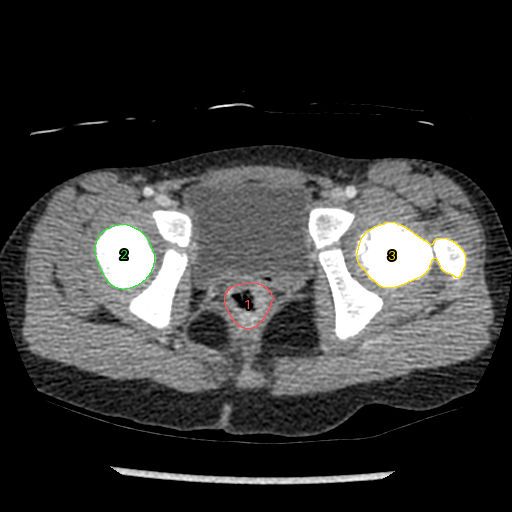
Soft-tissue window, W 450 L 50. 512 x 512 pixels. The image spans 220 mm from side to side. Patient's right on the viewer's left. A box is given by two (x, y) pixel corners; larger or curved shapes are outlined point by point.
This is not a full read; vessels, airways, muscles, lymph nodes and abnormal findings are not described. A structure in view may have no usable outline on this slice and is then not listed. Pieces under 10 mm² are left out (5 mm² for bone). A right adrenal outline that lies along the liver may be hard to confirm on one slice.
Axial CT, female aged 4, IV and oral contrast given.
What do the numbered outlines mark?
1: rectum
2: right femoral head
3: left femoral head
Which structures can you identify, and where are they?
- Urinary bladder: outline (282, 183) (302, 184) (309, 194) (307, 228) (312, 251) (309, 266) (300, 272) (233, 275) (212, 284) (200, 284) (193, 267) (193, 216) (188, 205) (188, 190) (202, 185)
- Rectum: (224, 283)-(272, 328)
- Right femoral head: outline (118, 224) (127, 224) (140, 230) (149, 240) (154, 253) (153, 267) (146, 279) (138, 285) (125, 289) (114, 287) (105, 279) (94, 251) (100, 233) (106, 228)
- Left femoral head: outline (385, 222) (400, 224) (430, 244) (436, 238) (447, 238) (455, 242) (463, 250) (466, 259) (461, 275) (458, 278) (443, 271) (434, 258) (429, 269) (420, 277) (395, 287) (378, 285) (359, 265) (356, 253) (364, 233)
- Other bones: outline (169, 249) (185, 255) (187, 261) (171, 300) (170, 319) (167, 325) (157, 327) (131, 312) (129, 307) (132, 300) (156, 278) (162, 267) (166, 251); (152, 210)-(191, 247); (309, 208)-(354, 248); outline (334, 248) (341, 251) (350, 276) (368, 291) (376, 294) (383, 302) (380, 309) (362, 329) (344, 339) (338, 337) (335, 331) (336, 313) (332, 290) (326, 272) (319, 261) (320, 252)
- Outer skin contour: outline (262, 144) (296, 146) (347, 157) (429, 160) (461, 172) (483, 191) (510, 234) (511, 271) (507, 299) (510, 303) (491, 354) (475, 384) (459, 398) (433, 409) (411, 411) (385, 406) (369, 407) (334, 429) (305, 437) (247, 436) (153, 427) (94, 413) (44, 392) (23, 361) (1, 303) (4, 299) (0, 271) (1, 241) (27, 210) (51, 188) (91, 170) (148, 165) (213, 150)